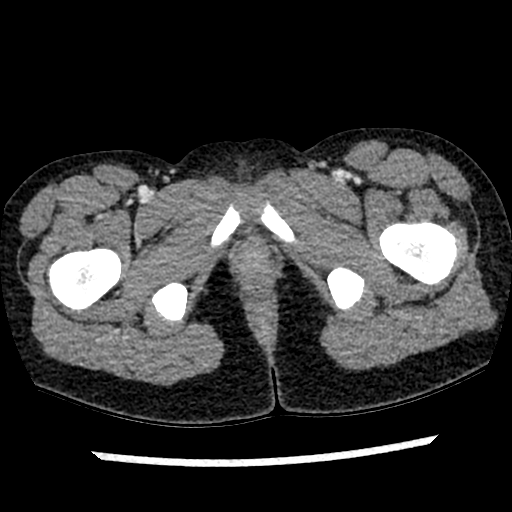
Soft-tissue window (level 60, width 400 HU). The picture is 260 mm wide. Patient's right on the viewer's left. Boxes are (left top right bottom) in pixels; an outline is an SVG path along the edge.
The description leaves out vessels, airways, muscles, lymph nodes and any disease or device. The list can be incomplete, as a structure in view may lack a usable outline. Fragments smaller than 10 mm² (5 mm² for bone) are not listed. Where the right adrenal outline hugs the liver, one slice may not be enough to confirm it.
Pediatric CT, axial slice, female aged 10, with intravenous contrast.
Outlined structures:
[{"structure": "rectum", "location": ["(246 252 264 276)"]},
{"structure": "upper right femur", "location": ["outline M91 250H110L113 252L119 261V276L91 304L83 309H75L62 302L54 293L50 280V270L55 262L68 254Z"], "area": "area 8.1 cm²"},
{"structure": "upper left femur", "location": ["outline M428 223L436 224L448 231L456 245L455 257L449 271L443 278L433 283L420 281L388 260L383 255L380 245L382 234L391 226Z"], "area": "area 8.9 cm²"},
{"structure": "remaining bones", "location": ["(152 283 187 320)", "outline M230 206L238 213L240 221L226 239L217 245H212L213 232Z", "outline M267 204H269L289 226L294 238L292 241H286L281 238L261 220V216Z", "(327 267 364 309)"]},
{"structure": "body surface (skin)", "location": ["outline M374 127L415 129L451 142L485 173L510 216V300L491 353L477 373L431 395L376 411L330 417L277 411L258 419L209 427L155 425L108 415L48 393L34 381L18 349L1 300L0 271L1 212L15 190L32 173L55 160L87 152L136 150L175 159L212 142L270 138L308 146L345 130Z"]}]